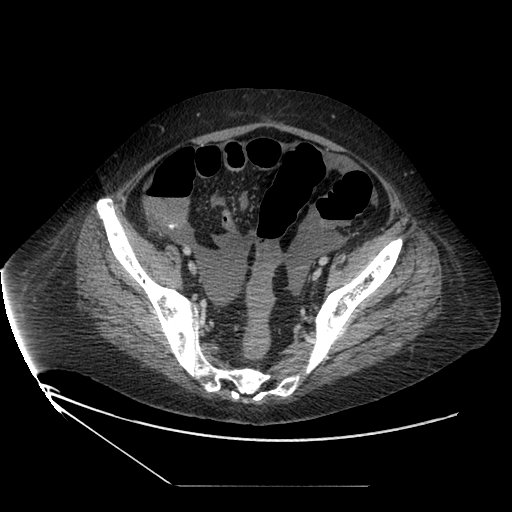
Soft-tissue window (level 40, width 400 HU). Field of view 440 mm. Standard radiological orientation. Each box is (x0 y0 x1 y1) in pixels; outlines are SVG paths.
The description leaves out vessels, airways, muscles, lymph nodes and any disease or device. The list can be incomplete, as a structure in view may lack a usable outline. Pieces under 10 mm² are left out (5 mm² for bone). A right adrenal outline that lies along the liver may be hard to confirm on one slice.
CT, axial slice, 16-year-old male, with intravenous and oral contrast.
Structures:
Large intestine: outline M184 144H189L194 148L193 165L196 171L193 191L189 197V216L177 227H161L154 224L147 215L143 197L144 185L158 161L168 152Z; outline M302 141L311 142L319 149L328 171L309 203L279 241L282 259L272 276V289L276 297L268 320L249 318L244 295L254 264L253 239L258 204L274 177L284 151Z; (313 168 374 226). Small intestine at (196 135 282 178); (220 207 237 233). Rectum at (242 321 270 361). The bones are at outline M104 198L111 200L144 271L162 287L173 288L196 310L199 322L197 340L209 364L221 370L251 369L266 374L268 378L255 391L240 392L232 380L224 377L218 380L219 389L208 391L204 379L191 375L179 363L160 328L147 294L123 268L110 247L103 220L96 208L98 201Z; (232 392 239 399); (253 392 266 400); outline M293 376H298L299 381L290 394L282 396L270 393V391L275 389L283 380Z; outline M396 239L401 241V248L388 276L344 320L339 327L338 337L330 345L326 356L307 372L306 367L316 340V317L326 298L333 291L351 281L372 257Z. Skin surface at outline M229 88H277L322 94L357 110L388 134L489 266L501 304L499 323L492 337L425 379L376 401L316 419L260 428L189 419L158 411L73 373L53 372L40 377L34 374L16 342L2 301L1 265L143 124L182 100Z.